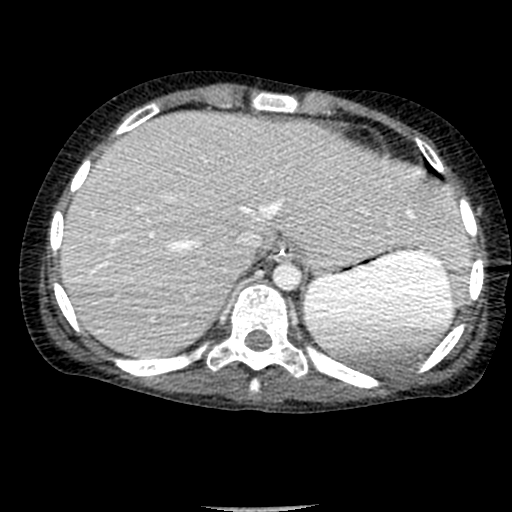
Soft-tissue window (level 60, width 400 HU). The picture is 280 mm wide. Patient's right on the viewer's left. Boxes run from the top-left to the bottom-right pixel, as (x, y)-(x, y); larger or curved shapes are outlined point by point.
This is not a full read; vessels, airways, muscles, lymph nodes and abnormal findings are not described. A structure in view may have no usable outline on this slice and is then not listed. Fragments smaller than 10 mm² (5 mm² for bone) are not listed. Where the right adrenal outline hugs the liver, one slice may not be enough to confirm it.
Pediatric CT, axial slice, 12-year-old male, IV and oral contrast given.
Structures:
| Structure | Location |
|---|---|
| Liver | outline (182, 110) (312, 119) (435, 177) (453, 198) (467, 240) (470, 262) (467, 294) (460, 303) (456, 302) (446, 262) (427, 245) (397, 245) (343, 267) (317, 271) (294, 244) (278, 240) (242, 272) (213, 324) (192, 343) (154, 359) (127, 355) (106, 346) (81, 321) (66, 291) (62, 269) (66, 219) (83, 183) (113, 144) (146, 122) |
| Spinal canal | (245, 331)-(270, 350) |
| Esophagus | (278, 248)-(285, 257) |
| Stomach | outline (401, 249) (426, 250) (443, 264) (453, 298) (453, 313) (439, 339) (421, 355) (399, 361) (353, 357) (320, 345) (304, 321) (303, 306) (309, 283) (314, 278) (336, 274) |
| Skeleton | (50, 212)-(64, 249); outline (55, 284) (58, 284) (63, 289) (71, 304) (78, 327) (77, 330) (71, 325) (63, 314) (57, 302) (54, 291); (71, 161)-(90, 191); outline (153, 103) (156, 105) (158, 109) (156, 113) (134, 128) (128, 131) (117, 133) (119, 127) (125, 120) (146, 104); (117, 357)-(189, 376); outline (255, 284) (265, 284) (284, 301) (287, 317) (286, 339) (301, 351) (307, 364) (307, 371) (298, 377) (278, 363) (254, 369) (243, 361) (233, 360) (215, 370) (207, 363) (208, 354) (214, 347) (232, 334) (231, 317) (240, 293) with a hole (255, 328) (264, 329) (270, 335) (272, 345) (268, 349) (255, 352) (244, 344) (247, 333); (250, 380)-(258, 390); (254, 93)-(297, 111); outline (309, 347) (321, 355) (371, 377) (376, 382) (376, 385) (370, 387) (360, 387) (320, 371) (317, 369) (309, 354); outline (416, 139) (420, 140) (423, 145) (428, 145) (431, 147) (443, 167) (441, 171) (430, 165) (430, 163) (424, 157); outline (460, 325) (463, 327) (463, 330) (453, 347) (438, 362) (428, 369) (421, 371) (420, 370) (423, 364) (427, 361) (434, 350) (445, 337); outline (462, 200) (464, 200) (468, 204) (476, 224) (476, 232) (473, 235) (465, 229) (465, 226) (463, 224) (461, 213) (459, 210) (460, 202); (470, 260)-(483, 299) |
| Outer skin contour | outline (194, 70) (238, 72) (327, 90) (386, 92) (430, 109) (466, 138) (493, 182) (510, 224) (511, 241) (510, 287) (500, 329) (481, 375) (470, 388) (448, 397) (407, 399) (319, 413) (226, 410) (170, 401) (71, 375) (56, 369) (40, 354) (23, 316) (19, 262) (26, 222) (46, 173) (73, 131) (103, 103) (142, 82) |